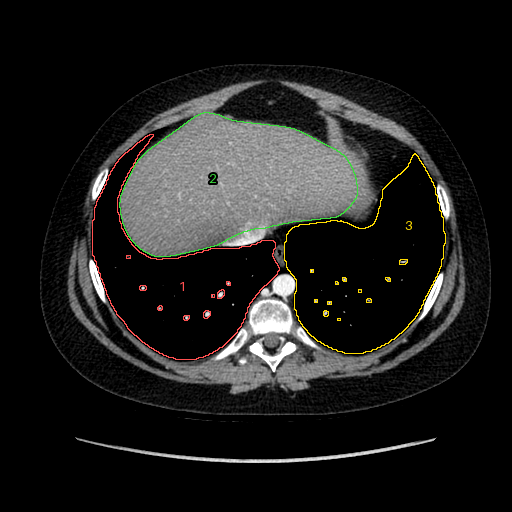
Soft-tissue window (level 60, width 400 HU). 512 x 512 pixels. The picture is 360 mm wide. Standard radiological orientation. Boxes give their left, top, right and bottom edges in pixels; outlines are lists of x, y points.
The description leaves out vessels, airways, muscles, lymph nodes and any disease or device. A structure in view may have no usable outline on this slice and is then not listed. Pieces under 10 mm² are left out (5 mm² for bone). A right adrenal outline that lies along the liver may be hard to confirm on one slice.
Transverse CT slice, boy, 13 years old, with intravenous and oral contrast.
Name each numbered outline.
1: right lung
2: liver
3: left lung
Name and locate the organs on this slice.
- Vertebral canal: outline (271, 332) (277, 335) (282, 340) (282, 345) (276, 349) (269, 349) (265, 347) (262, 343) (263, 338)
- Right lung: outline (149, 134) (153, 136) (137, 156) (117, 198) (121, 227) (140, 252) (157, 259) (177, 258) (210, 248) (238, 248) (261, 240) (275, 242) (272, 255) (279, 267) (277, 274) (249, 304) (237, 332) (222, 347) (196, 359) (168, 357) (134, 335) (111, 305) (92, 255) (94, 207) (108, 175) (118, 159); area 84.8 cm²
- Left lung: outline (414, 153) (433, 182) (443, 217) (445, 243) (437, 276) (415, 318) (394, 339) (363, 353) (332, 349) (311, 336) (298, 320) (294, 309) (296, 280) (284, 260) (286, 234) (299, 224) (330, 220) (341, 220) (359, 228) (371, 225) (378, 212) (382, 189) (408, 165); area 97.4 cm²
- Esophagus: left=274, top=243, right=283, bottom=264
- Liver: outline (203, 112) (237, 121) (294, 128) (336, 149) (353, 169) (356, 198) (336, 217) (255, 228) (217, 245) (176, 255) (154, 256) (143, 251) (130, 239) (122, 223) (119, 202) (124, 185) (135, 163) (148, 149); area 117.1 cm²
- Bone: outline (90, 261) (92, 261) (95, 265) (97, 274) (101, 282) (103, 288) (103, 299) (99, 296) (92, 280) (90, 274); outline (104, 166) (106, 166) (107, 168) (105, 180) (98, 194) (95, 197) (93, 197) (92, 190) (94, 184) (100, 173) (104, 169); outline (242, 329) (245, 330) (247, 333) (242, 344) (235, 351) (223, 357) (219, 357) (219, 355) (237, 338) (238, 334); outline (262, 300) (276, 300) (286, 305) (291, 317) (291, 325) (289, 327) (289, 331) (269, 331) (265, 333) (254, 332) (250, 323) (250, 312) (254, 305); outline (255, 342) (257, 342) (261, 346) (262, 353) (268, 356) (275, 356) (279, 354) (282, 348) (288, 342) (294, 344) (295, 349) (292, 352) (285, 355) (279, 361) (275, 367) (275, 370) (273, 371) (270, 365) (265, 360) (250, 350) (250, 346); left=297, top=328, right=313, bottom=345; outline (439, 275) (442, 276) (442, 282) (439, 291) (430, 308) (421, 317) (424, 311) (424, 305) (426, 300); outline (439, 185) (443, 188) (447, 197) (447, 202) (449, 205) (449, 213) (447, 216) (443, 213) (440, 205) (440, 200) (438, 196)
- Body surface (skin): outline (227, 64) (303, 64) (375, 78) (414, 97) (442, 126) (477, 192) (487, 231) (491, 266) (491, 295) (483, 335) (470, 359) (451, 378) (419, 395) (355, 413) (200, 415) (151, 407) (118, 397) (87, 380) (61, 355) (42, 314) (40, 262) (48, 222) (68, 173) (103, 122) (130, 98) (170, 78)